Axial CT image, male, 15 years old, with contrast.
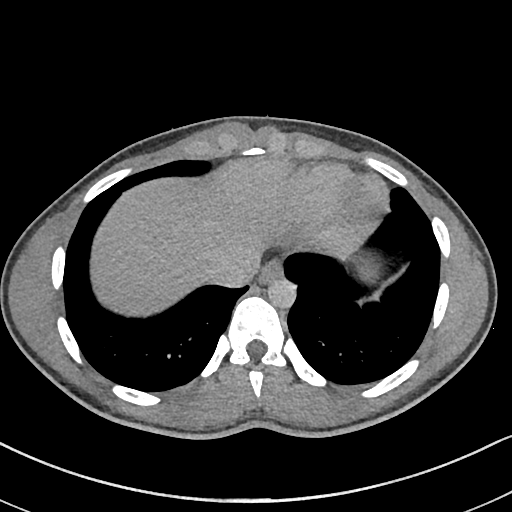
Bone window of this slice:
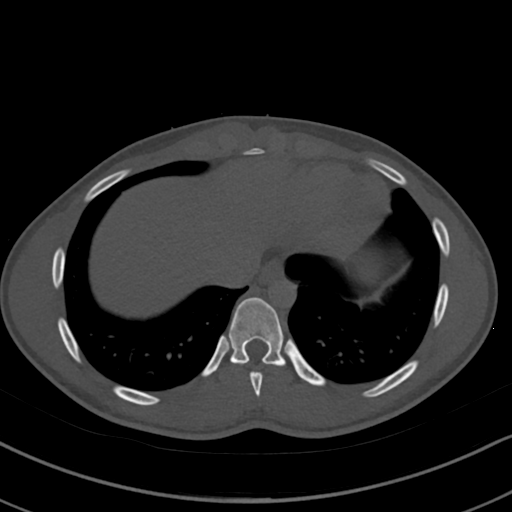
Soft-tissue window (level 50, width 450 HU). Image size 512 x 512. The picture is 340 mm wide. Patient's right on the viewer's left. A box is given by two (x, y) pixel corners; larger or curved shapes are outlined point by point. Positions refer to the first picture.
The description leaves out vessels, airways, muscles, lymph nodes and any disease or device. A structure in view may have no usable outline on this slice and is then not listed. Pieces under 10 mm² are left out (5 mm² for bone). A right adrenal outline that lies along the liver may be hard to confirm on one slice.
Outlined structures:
Right lung: outline (180, 160) (206, 162) (209, 166) (197, 175) (163, 175) (122, 191) (97, 225) (87, 259) (89, 286) (96, 302) (104, 310) (126, 319) (145, 320) (157, 316) (203, 286) (221, 286) (231, 291) (229, 320) (205, 366) (186, 383) (159, 391) (144, 391) (109, 379) (82, 352) (66, 318) (66, 251) (84, 209) (99, 194) (129, 176); about 65.5 cm² on this slice
Liver: outline (245, 158) (267, 158) (294, 164) (285, 184) (284, 203) (288, 226) (300, 238) (315, 237) (342, 226) (381, 220) (360, 245) (382, 260) (384, 265) (379, 280) (373, 285) (366, 283) (336, 256) (299, 250) (284, 257) (274, 245) (262, 253) (238, 257) (154, 313) (130, 316) (104, 306) (92, 286) (91, 251) (96, 232) (118, 199) (130, 188) (146, 182) (163, 178) (199, 179) (224, 164); about 105.6 cm² on this slice
Spinal canal: (247, 340)-(266, 358)
Esophagus: (258, 257)-(281, 285); about 2.0 cm² on this slice
Left lung: outline (396, 188) (402, 188) (420, 208) (429, 221) (439, 248) (439, 279) (431, 316) (417, 348) (394, 371) (372, 381) (337, 383) (319, 373) (305, 359) (290, 332) (288, 314) (298, 295) (298, 283) (286, 275) (284, 264) (294, 254) (325, 257) (352, 284) (357, 294) (352, 301) (360, 309) (367, 304) (380, 304) (387, 290) (406, 273) (412, 262) (401, 248) (384, 245) (376, 239) (392, 212) (391, 194); about 71.7 cm² on this slice
Heart: outline (311, 162) (340, 162) (355, 175) (375, 174) (382, 178) (388, 191) (388, 206) (384, 215) (373, 221) (338, 225) (310, 236) (297, 234) (288, 217) (287, 187) (293, 173) (300, 166); about 25.8 cm² on this slice
Skeleton: (51, 247)-(64, 288); outline (61, 317) (65, 320) (77, 344) (81, 362) (76, 361) (71, 356) (62, 341) (57, 327) (58, 319); outline (123, 169) (128, 169) (130, 171) (121, 179) (101, 191) (88, 201) (84, 200) (85, 195) (94, 184) (102, 178); outline (115, 386) (123, 386) (147, 393) (155, 396) (159, 399) (159, 401) (147, 406) (129, 402) (115, 394) (113, 391) (113, 388); outline (249, 297) (261, 298) (276, 311) (283, 334) (280, 354) (285, 360) (285, 364) (282, 366) (265, 364) (261, 359) (268, 347) (262, 340) (254, 338) (246, 344) (245, 350) (249, 357) (246, 363) (232, 363) (230, 357) (233, 350) (230, 347) (217, 369) (209, 375) (203, 376) (201, 374) (214, 354) (220, 337) (222, 335) (228, 337) (238, 304); (243, 148)-(264, 154); (249, 371)-(262, 396); outline (288, 339) (291, 339) (304, 360) (325, 380) (325, 383) (322, 386) (312, 385) (303, 380) (297, 374) (291, 360) (284, 351) (284, 346); outline (413, 360) (416, 360) (418, 362) (415, 371) (408, 378) (395, 387) (374, 397) (366, 397) (362, 394) (363, 392) (372, 388) (383, 379); outline (369, 158) (380, 161) (397, 170) (405, 178) (406, 183) (404, 185) (401, 185) (372, 167) (367, 162) (367, 159); (432, 217)-(450, 256); outline (443, 283) (446, 284) (448, 287) (448, 302) (441, 321) (437, 326) (434, 327) (434, 308) (440, 286)
Outer skin contour: outline (227, 116) (291, 118) (363, 134) (413, 162) (457, 203) (489, 252) (495, 272) (497, 300) (485, 338) (449, 380) (405, 411) (348, 433) (299, 437) (256, 427) (213, 439) (184, 439) (122, 425) (94, 413) (56, 386) (22, 352) (1, 320) (0, 276) (1, 267) (28, 226) (70, 187) (123, 148) (173, 128)